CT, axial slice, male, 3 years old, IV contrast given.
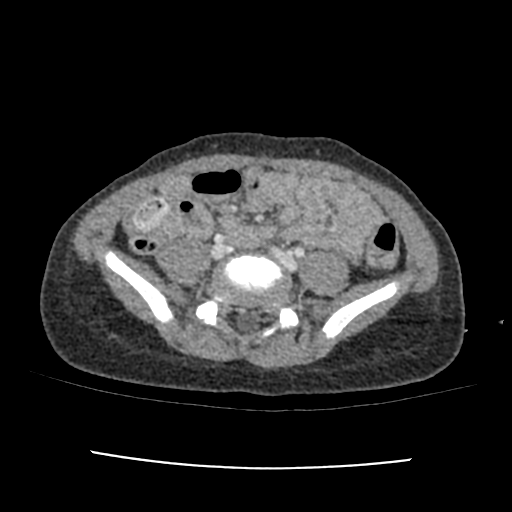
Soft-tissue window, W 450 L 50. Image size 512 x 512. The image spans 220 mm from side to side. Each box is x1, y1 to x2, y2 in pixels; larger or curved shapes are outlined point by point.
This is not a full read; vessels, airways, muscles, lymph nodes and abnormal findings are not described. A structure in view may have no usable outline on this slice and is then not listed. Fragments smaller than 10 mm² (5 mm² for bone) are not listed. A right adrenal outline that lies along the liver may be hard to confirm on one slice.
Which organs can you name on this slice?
Small intestine and large intestine.
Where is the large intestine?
At x1=122 y1=194 x2=170 y2=256; x1=244 y1=165 x2=261 y2=174; x1=365 y1=221 x2=398 y2=270.
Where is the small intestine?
Outline [217, 168, 239, 168, 247, 176, 280, 171, 347, 180, 368, 192, 382, 207, 385, 217, 367, 235, 363, 260, 356, 266, 350, 265, 337, 253, 308, 251, 283, 238, 271, 239, 252, 249, 235, 246, 221, 230, 206, 241, 195, 236, 171, 241, 163, 224, 171, 214, 172, 206, 158, 191, 159, 184, 174, 174].
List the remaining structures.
- Skeleton: outline [108, 252, 112, 252, 130, 269, 159, 291, 165, 298, 167, 306, 171, 312, 172, 316, 170, 319, 165, 322, 158, 319, 141, 294, 128, 281, 107, 265, 105, 256]; x1=196 y1=301 x2=218 y2=325; x1=225 y1=255 x2=281 y2=289; x1=260 y1=329 x2=273 y2=339; x1=279 y1=308 x2=298 y2=327; outline [392, 282, 396, 284, 395, 293, 392, 296, 370, 306, 356, 315, 342, 328, 340, 332, 333, 337, 326, 336, 325, 332, 323, 331, 323, 327, 335, 312, 353, 301, 366, 296]
- Outer skin contour: outline [226, 132, 331, 138, 380, 164, 410, 188, 445, 230, 461, 273, 465, 314, 463, 339, 445, 368, 423, 381, 384, 390, 270, 397, 189, 392, 123, 383, 81, 371, 59, 356, 44, 330, 40, 292, 48, 256, 61, 227, 90, 197, 152, 156, 194, 138]